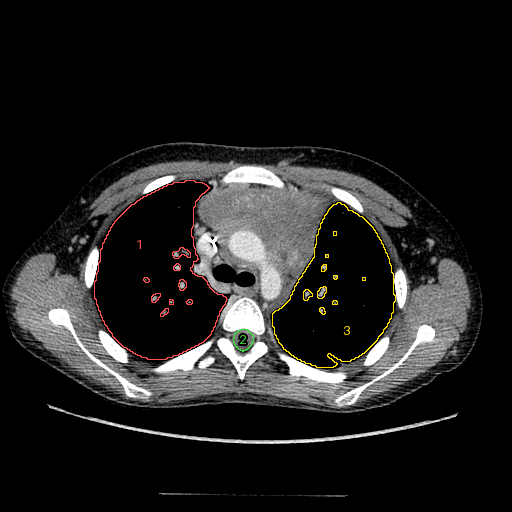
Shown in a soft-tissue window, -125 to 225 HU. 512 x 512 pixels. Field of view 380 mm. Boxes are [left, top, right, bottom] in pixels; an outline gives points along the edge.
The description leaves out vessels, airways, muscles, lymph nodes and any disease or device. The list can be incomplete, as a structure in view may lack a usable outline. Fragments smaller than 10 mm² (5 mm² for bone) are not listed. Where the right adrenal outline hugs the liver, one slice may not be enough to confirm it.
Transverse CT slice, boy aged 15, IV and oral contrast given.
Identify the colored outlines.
1: right lung
2: spinal canal
3: left lung
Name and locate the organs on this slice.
- Spinal canal: [233, 329, 253, 351]
- Right lung: outline 185,180 202,182 209,187 193,208 191,235 198,259 190,269 227,299 211,334 203,342 166,359 147,359 123,347 102,320 94,298 100,249 114,221 131,204 167,184 with a hole 181,247 190,253 189,257 184,254 177,258 173,256 172,253 with a hole 181,279 186,283 182,290 178,285 with a hole 156,293 160,295 153,302 151,297
- Left lung: outline 337,202 362,216 377,233 391,265 395,301 387,326 364,353 350,361 341,361 329,353 327,355 337,364 316,367 283,349 274,334 272,313 290,298 314,256 320,223 328,209 with a hole 324,286 326,291 319,298 317,292 with a hole 306,289 312,295 305,300 303,292
- Esophagus: [234, 286, 254, 296]
- Bones: outline 57,308 64,309 67,312 76,337 89,353 109,369 138,388 146,390 149,394 146,394 143,397 139,398 129,396 125,392 121,382 112,373 96,363 82,349 68,328 61,324 54,324 50,320 48,317 48,313 50,310; [85, 250, 97, 286]; outline 101,331 106,333 124,350 126,354 125,362 119,361 109,354 101,342 99,336 99,333; outline 166,176 171,176 172,179 150,191 144,192 145,188 150,183; outline 208,342 210,342 208,348 193,363 191,369 184,370 178,368 169,371 157,370 157,368 174,358; [199, 358, 213, 367]; outline 221,338 229,340 233,346 235,353 238,356 242,357 250,353 257,342 262,342 267,349 262,355 248,366 244,372 243,378 240,378 238,371 232,361 218,345 218,341; outline 244,166 263,168 271,172 282,184 279,187 261,182 225,181 225,177 230,172; [224, 298, 263, 334]; outline 282,355 323,372 341,373 344,375 344,377 339,382 330,383 325,381 314,380 304,375 292,375 290,373 290,367 287,362 281,357; outline 333,189 343,190 353,196 359,202 362,210 360,211 347,202 338,198 334,195 332,191; outline 370,382 371,383 361,391 355,401 352,403 344,404 340,401 336,401 339,397 344,394; outline 386,337 388,339 388,345 385,351 373,363 368,365 365,364 366,358 370,351 380,340; outline 422,325 428,325 434,330 434,336 432,340 420,342 417,344 397,367 384,376 374,380 396,364 405,355 415,341 418,328; [394, 270, 406, 307]
- Skin surface: outline 176,142 331,148 372,160 398,175 451,224 479,282 481,321 467,356 451,371 390,405 345,415 244,403 183,409 127,407 91,393 40,362 18,342 10,325 2,296 2,285 10,270 98,172 138,150